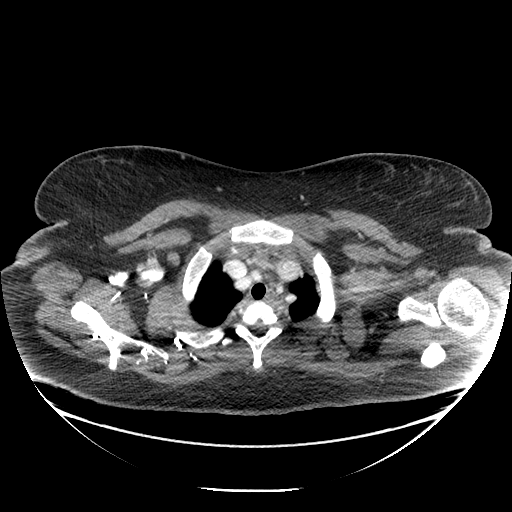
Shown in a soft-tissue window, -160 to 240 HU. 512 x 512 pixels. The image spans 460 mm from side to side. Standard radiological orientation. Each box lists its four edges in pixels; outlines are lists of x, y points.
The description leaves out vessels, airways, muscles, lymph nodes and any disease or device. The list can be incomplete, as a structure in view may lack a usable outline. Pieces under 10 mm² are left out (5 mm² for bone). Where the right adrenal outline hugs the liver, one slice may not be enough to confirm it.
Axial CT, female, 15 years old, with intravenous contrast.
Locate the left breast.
Outline (367, 152) (423, 156) (461, 168) (475, 178) (488, 195) (492, 212) (488, 225) (461, 235) (415, 235) (373, 215) (311, 199) (293, 183) (296, 174) (306, 166).
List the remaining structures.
Vertebral canal: outline (256, 322) (264, 324) (266, 330) (260, 334) (253, 332) (249, 326)
Right lung: outline (214, 264) (220, 265) (222, 272) (230, 279) (231, 286) (239, 292) (241, 296) (221, 322) (215, 325) (207, 325) (195, 318) (192, 304) (195, 300) (203, 276)
Left lung: outline (305, 276) (311, 278) (313, 282) (314, 291) (317, 296) (317, 305) (313, 312) (309, 315) (301, 319) (295, 319) (291, 314) (291, 305) (299, 298) (299, 296) (297, 293) (291, 290) (291, 285) (297, 280) (301, 280)
Right breast: outline (125, 145) (191, 154) (246, 172) (248, 181) (239, 191) (215, 200) (171, 198) (73, 221) (43, 221) (37, 217) (34, 210) (36, 192) (58, 164) (81, 152)
Bone: outline (79, 301) (88, 304) (97, 311) (112, 329) (133, 340) (148, 344) (161, 353) (165, 353) (167, 355) (165, 363) (165, 359) (153, 349) (152, 353) (148, 352) (146, 354) (148, 357) (147, 359) (141, 353) (141, 350) (144, 347) (141, 344) (139, 345) (134, 342) (123, 341) (118, 346) (120, 355) (122, 356) (117, 359) (116, 367) (112, 369) (109, 366) (110, 350) (106, 344) (99, 338) (96, 340) (93, 339) (93, 331) (88, 324) (75, 319) (70, 312) (73, 306); outline (219, 327) (222, 328) (222, 336) (218, 341) (207, 347) (198, 348) (180, 338) (178, 339) (179, 343) (175, 339) (177, 332) (189, 331) (194, 333) (203, 333) (208, 330); outline (201, 248) (204, 248) (211, 255) (211, 257) (204, 272) (200, 277) (192, 298) (187, 300) (183, 293) (185, 278) (187, 274) (187, 267); left=223, top=338, right=232, bottom=345; outline (259, 220) (277, 224) (285, 229) (291, 230) (293, 234) (292, 240) (289, 243) (279, 244) (267, 243) (264, 241) (233, 241) (231, 238) (232, 228) (237, 226) (243, 226); outline (239, 324) (245, 327) (253, 336) (257, 338) (265, 336) (271, 328) (279, 328) (281, 330) (263, 348) (260, 356) (262, 363) (259, 367) (255, 367) (253, 364) (254, 356) (250, 344) (236, 332) (237, 325); outline (255, 302) (263, 302) (268, 305) (276, 316) (276, 321) (267, 324) (264, 323) (263, 320) (259, 317) (255, 322) (251, 324) (245, 322) (242, 318) (243, 313) (241, 310) (243, 312) (249, 305); outline (318, 253) (324, 259) (330, 269) (330, 279) (334, 296) (334, 313) (331, 318) (327, 321) (324, 321) (317, 314) (321, 300) (321, 292) (319, 279) (313, 265) (313, 259); outline (457, 278) (466, 280) (489, 302) (490, 314) (488, 320) (472, 337) (469, 339) (461, 335) (442, 319) (439, 326) (429, 325) (416, 318) (401, 319) (398, 314) (399, 305) (408, 297) (423, 304) (431, 303) (437, 313) (440, 292) (448, 283); outline (433, 341) (439, 343) (444, 350) (445, 358) (438, 364) (429, 367) (421, 361) (421, 357) (424, 350)
Body surface (skin): outline (128, 145) (178, 150) (257, 172) (291, 170) (365, 152) (426, 156) (465, 170) (481, 184) (489, 197) (491, 219) (485, 231) (487, 236) (497, 248) (511, 254) (510, 294) (494, 351) (485, 368) (446, 413) (426, 428) (406, 423) (323, 437) (243, 441) (175, 435) (92, 417) (66, 416) (33, 380) (22, 360) (2, 296) (1, 270) (40, 227) (35, 197) (43, 180) (56, 166) (87, 150)